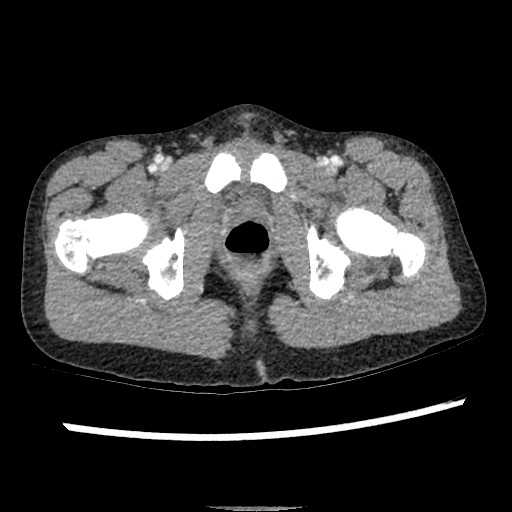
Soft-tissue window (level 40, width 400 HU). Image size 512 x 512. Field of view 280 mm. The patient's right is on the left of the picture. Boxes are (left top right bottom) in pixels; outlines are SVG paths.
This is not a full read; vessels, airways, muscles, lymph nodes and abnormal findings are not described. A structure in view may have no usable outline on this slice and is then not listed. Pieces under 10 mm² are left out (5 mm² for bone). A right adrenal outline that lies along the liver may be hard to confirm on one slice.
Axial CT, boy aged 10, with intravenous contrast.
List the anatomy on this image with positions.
Urinary bladder at (244 187 266 201). Rectum at (222 219 273 275). The prostate is at (242 203 264 217). Right proximal femur at outline M123 212L142 216L149 223L147 236L137 247L104 257H93L89 261L88 270L82 274L70 271L64 266L53 244L63 221L110 216Z. The left proximal femur is at outline M351 207L374 212L395 227L415 234L422 241L425 249V259L420 270L413 275L405 276L400 259L396 255L369 256L347 249L338 236L335 217Z. Other bones at (142 229 184 299); (205 153 240 193); (250 153 286 192); (307 226 350 298). Skin surface: outline M242 104L267 108L317 130L379 132L402 138L422 149L438 166L449 186L481 275L485 309L479 325L461 338L366 373L325 381L253 387H187L135 381L66 365L41 351L24 325L20 292L26 211L34 185L44 168L57 155L83 142L107 136L175 130L219 108Z.